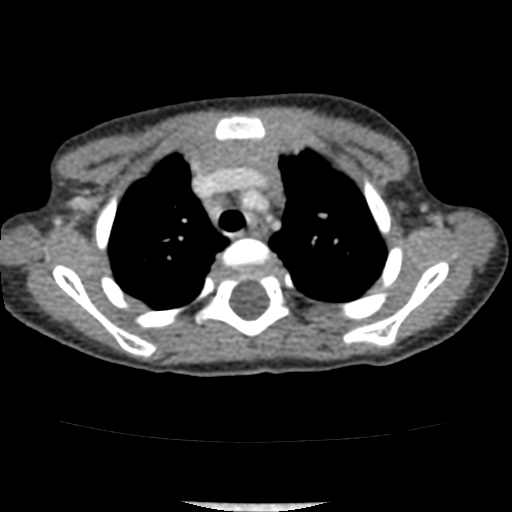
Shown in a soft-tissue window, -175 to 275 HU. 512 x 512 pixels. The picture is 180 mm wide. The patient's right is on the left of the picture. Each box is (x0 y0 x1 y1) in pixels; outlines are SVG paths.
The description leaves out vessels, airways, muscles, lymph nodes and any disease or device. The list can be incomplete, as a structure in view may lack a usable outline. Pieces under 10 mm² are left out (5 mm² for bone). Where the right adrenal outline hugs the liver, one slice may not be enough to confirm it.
Pediatric CT, axial slice, girl, younger than 2 years, IV and oral contrast given.
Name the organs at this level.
Right lung, thymus, spinal canal, esophagus and left lung.
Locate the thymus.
Outline M236 141L258 142L267 147L277 166L281 188L279 193H274L270 189L266 176L256 167L236 163L209 171H203L198 166L197 154L202 146Z.
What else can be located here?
Right lung: outline M174 154L187 165L189 189L210 225L227 242L213 255L201 288L190 301L177 307L156 309L119 284L112 267L109 245L118 208L127 192Z
Spinal canal: outline M245 283H252L260 286L267 298L266 308L257 316L251 318L241 316L235 310L232 304V295L235 289L239 285Z
Esophagus: (250 220 267 238)
Left lung: outline M307 150L356 188L385 249L379 274L353 299L336 301L308 295L296 286L290 270L270 246L271 238L282 229L288 201L280 161L297 158Z
Skeleton: outline M57 266H63L71 270L79 278L90 302L113 325L151 344L155 349L147 356L132 353L124 349L98 319L59 286L53 275V271Z; (96 202 115 248); (102 278 125 307); (139 310 175 327); outline M268 276H272L277 280L281 292L280 305L287 310V314L276 319L260 332L249 335L220 319L205 318L197 320V316L212 303L220 284L227 280L235 282L228 299L231 310L243 320H256L270 306L271 300L260 281L262 278Z; (202 280 211 294); outline M233 117L257 118L263 126V136L259 138H217L215 130L218 123L225 118Z; outline M242 239H253L261 242L267 248L266 256L263 259L251 262L228 264L223 258L224 253L235 242Z; outline M440 262H445L448 266L447 274L444 279L402 320L397 328L394 340L391 343L379 345L372 341L364 340L347 343L344 340V336L353 330L387 319L398 312L409 301L423 274L429 268Z; (346 294 383 319); (365 185 390 231); (383 249 401 285)
Outer skin contour: outline M290 92L339 96L378 112L407 139L425 180L439 196L482 212L510 236V270L476 314L456 333L428 349L387 364L309 372L195 376L137 369L93 357L34 330L1 305V221L27 210L43 197L54 158L68 140L107 120L159 106L213 97Z